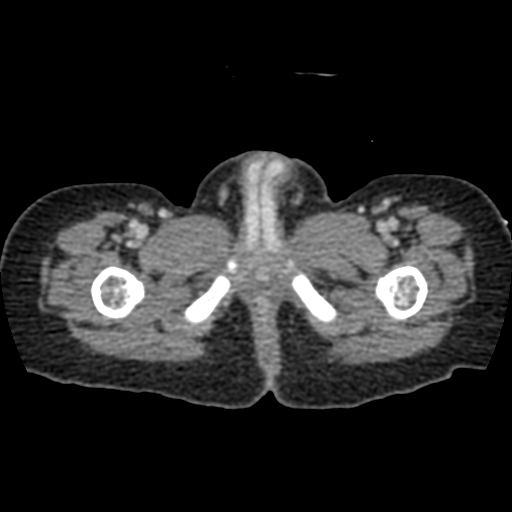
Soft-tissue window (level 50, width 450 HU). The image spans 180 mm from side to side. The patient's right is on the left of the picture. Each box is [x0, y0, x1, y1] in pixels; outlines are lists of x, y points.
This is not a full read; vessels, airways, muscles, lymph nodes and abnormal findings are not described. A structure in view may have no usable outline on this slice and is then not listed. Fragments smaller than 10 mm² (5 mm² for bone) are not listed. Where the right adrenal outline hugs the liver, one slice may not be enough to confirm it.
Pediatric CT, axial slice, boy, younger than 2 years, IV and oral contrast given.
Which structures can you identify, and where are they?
Right proximal femur at outline 108,266 129,270 142,283 144,298 139,301 125,317 112,317 101,313 92,300 90,294 92,283 98,273. The left proximal femur is at outline 408,265 415,267 421,273 427,285 427,293 421,307 416,313 406,317 396,318 386,311 376,295 376,286 380,277 396,268. Other bones at outline 219,276 223,276 228,280 229,287 227,291 221,297 205,319 198,322 192,322 187,319 185,315 186,310 212,286 217,277; outline 300,274 306,277 311,286 335,311 334,317 329,321 323,321 315,316 294,289 292,285 293,279. Skin surface at outline 252,151 280,153 309,165 324,180 327,193 334,201 344,192 377,178 407,173 450,176 472,184 488,196 510,218 511,271 507,299 510,308 484,360 419,389 356,406 330,409 285,405 271,394 248,406 214,407 151,393 67,384 45,377 29,366 1,309 4,299 0,241 1,235 30,205 67,186 129,182 172,196 176,204 188,207 194,198 194,189 214,167.